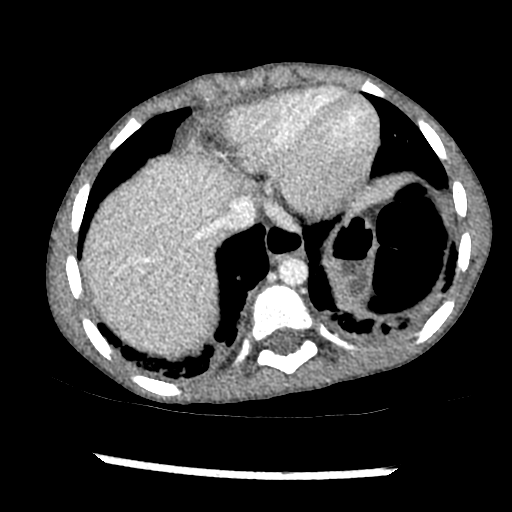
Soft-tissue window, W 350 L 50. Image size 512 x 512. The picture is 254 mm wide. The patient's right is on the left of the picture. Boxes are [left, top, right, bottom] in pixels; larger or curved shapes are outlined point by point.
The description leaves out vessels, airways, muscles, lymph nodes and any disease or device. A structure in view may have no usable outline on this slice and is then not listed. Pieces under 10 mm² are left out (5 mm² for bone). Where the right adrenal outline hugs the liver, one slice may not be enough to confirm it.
Pediatric CT, axial slice, male, 9 years old, contrast-enhanced.
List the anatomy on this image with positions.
The right lung is at outline 186,107 189,108 190,113 175,129 169,149 164,153 149,157 135,172 100,201 81,240 82,220 92,185 112,153 151,118; [100, 325, 116, 342]; outline 125,346 128,346 137,352 144,354 146,358 159,358 166,362 182,362 189,356 192,358 197,358 202,354 205,346 210,346 213,352 209,358 209,364 207,368 201,373 188,377 184,376 184,374 186,373 186,368 183,367 178,376 169,377 165,374 165,372 168,370 166,368 160,367 157,370 149,369 145,367 142,361 139,362 136,359 127,359 121,351 122,347; outline 255,225 260,225 265,230 263,241 269,268 265,276 247,291 245,302 235,324 237,333 233,342 227,344 224,340 219,341 215,337 221,318 216,251 224,241. The liver is at outline 168,152 198,153 215,158 255,184 264,197 264,209 259,219 225,238 213,250 219,319 204,348 184,359 142,352 117,336 96,312 82,276 84,243 100,204 146,163; outline 403,172 410,172 416,175 418,179 410,180 403,183 379,203 346,215 344,214 346,209 355,200 370,179 380,178. Heart at outline 306,83 333,83 353,89 371,104 379,123 377,147 360,190 342,210 327,218 306,221 225,161 200,151 183,152 173,146 181,124 206,107. Esophagus: [265, 225, 304, 265]. The vertebral canal is at [270, 328, 298, 354]. Left lung at outline 322,221 336,221 319,248 319,264 325,273 330,289 329,291 336,308 335,311 329,309 317,309 310,300 308,292 308,276 310,269 308,266 308,256 304,248 304,237 302,234 304,227 311,226; outline 335,314 338,316 342,314 349,314 356,322 370,320 373,324 370,330 367,332 363,331 358,333 355,331 348,331 342,327 337,319 333,318; outline 366,94 390,102 419,129 447,175 446,187 437,189 415,172 406,169 372,176 374,159 380,147 380,117 376,108 365,96; [445, 245, 457, 285]. Stomach: outline 357,213 368,218 374,232 371,273 361,306 355,311 341,311 336,303 326,267 325,250 337,228 347,218. Large bowel at outline 421,180 441,196 452,233 441,289 431,303 410,321 394,324 359,317 357,315 370,289 377,245 373,214 402,186. Bone at [66, 256, 81, 298]; outline 86,184 89,186 89,188 85,207 79,226 77,230 74,231 71,226 71,213 73,203 80,189; outline 85,319 89,320 96,327 109,346 109,359 98,351 87,336 83,326 83,321; [110, 118, 140, 148]; outline 135,376 143,376 172,384 175,386 179,393 169,396 156,394 143,388 134,381 133,379; [238, 340, 248, 359]; [253, 286, 311, 339]; outline 306,341 312,342 315,345 317,351 291,373 286,373 270,365 260,364 258,362 258,357 263,350 269,350 274,354 286,356 299,350; outline 322,326 330,334 334,335 352,347 345,347 324,336 320,332 320,328; [362, 81, 383, 95]; outline 448,301 453,302 453,307 449,315 428,338 419,342 419,334 426,322 440,307; outline 420,121 426,123 441,140 445,150 446,156 444,158 440,157 436,153 426,139 420,129; [453, 182, 466, 216]; [458, 233, 470, 270]. Body surface (skin) at outline 277,62 333,64 366,72 416,104 448,133 472,168 487,200 491,242 483,269 452,326 430,348 398,367 314,390 241,403 175,405 142,398 90,363 69,343 54,321 46,291 46,258 60,205 91,151 117,121 139,104 198,76.